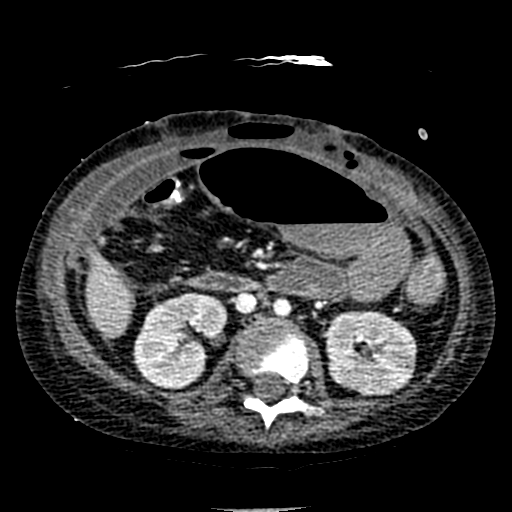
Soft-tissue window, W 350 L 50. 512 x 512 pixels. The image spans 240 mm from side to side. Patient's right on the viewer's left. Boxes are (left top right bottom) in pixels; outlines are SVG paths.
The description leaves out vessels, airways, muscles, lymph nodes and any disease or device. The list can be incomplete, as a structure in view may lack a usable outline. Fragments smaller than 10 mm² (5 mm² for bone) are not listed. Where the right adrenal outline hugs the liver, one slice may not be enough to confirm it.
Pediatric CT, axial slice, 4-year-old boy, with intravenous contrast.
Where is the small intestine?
Outline M386 226L398 227L406 234L411 245V256L398 286L379 301L364 302L351 297L307 299L275 291L265 283L271 274L302 255L343 267L376 232Z.
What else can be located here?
- Liver: outline M96 252L123 279L132 296V309L127 326L121 334L113 338L105 337L97 331L90 318L86 301L85 286L90 261Z
- Right kidney: outline M189 293L209 295L219 300L225 308L226 321L216 336L201 334L198 337L206 355L201 374L178 389L161 387L147 380L139 371L134 358L135 341L154 306Z
- Large intestine: (140 174 187 208); outline M240 145L282 148L328 164L376 195L389 208L392 217L350 257H333L291 245L273 226L255 225L227 214L200 186L196 177L198 164L221 150Z; (406 254 444 306)
- Duodenum: (182 271 264 292)
- Spinal canal: (254 375 284 401)
- Left kidney: outline M351 311L383 314L403 325L413 336L417 350L415 368L402 388L390 393L368 395L343 387L333 379L326 357L328 328L337 316Z
- Bones: outline M291 397H295L305 404L313 407V411H303L297 409L294 411L280 412L267 425L262 415L258 411L246 407L244 404V402L248 398H256L267 406L271 407L282 400Z; (261 338 307 381)
- Skin surface: outline M199 110L307 118L351 130L421 168L456 202L473 227L487 258L495 297V325L489 351L479 372L465 391L435 420L391 441L340 453H202L136 443L98 432L65 412L40 386L20 347L15 309L24 258L48 200L80 161L112 138L163 116Z